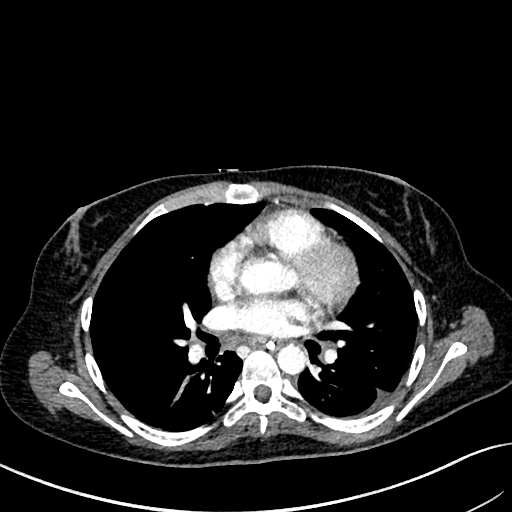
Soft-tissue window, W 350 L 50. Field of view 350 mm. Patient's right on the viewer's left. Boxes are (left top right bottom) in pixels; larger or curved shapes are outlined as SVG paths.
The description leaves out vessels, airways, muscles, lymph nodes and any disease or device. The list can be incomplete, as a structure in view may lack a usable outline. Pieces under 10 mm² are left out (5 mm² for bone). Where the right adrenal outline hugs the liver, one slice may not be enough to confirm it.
Axial CT image, female, 15 years old, contrast given.
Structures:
- Spinal canal: (253 384 271 402)
- Right lung: outline M213 203H261L263 207L240 232L213 253L207 274L211 307L199 322L188 311L184 314L185 324L191 331L185 342L187 358L196 364L205 354V345L196 334L199 329L215 336L224 350L234 352L242 366L223 406L208 421L191 429L168 431L138 419L108 388L90 339L92 304L112 262L147 223L185 206Z
- Left lung: outline M315 208H325L344 216L383 244L403 270L413 295L417 334L408 367L392 391L380 394L368 408L354 415L323 413L302 396L297 385L300 374L311 365L306 341L316 340L320 333L343 326L338 316L359 283L352 251L340 235L313 215Z with a hole M321 340L340 344L337 357L330 364L319 359Z
- Heart: outline M273 204L302 208L335 230L351 248L358 267L357 288L330 321L306 337H258L234 327L217 307L208 284L209 265L214 253L242 231L262 209Z
- Esophagus: (257 338 280 355)
- Right breast: outline M91 204H97L103 214L101 239L93 261L86 273L77 279L69 280L64 277L58 264L57 250L60 236L67 219L79 208Z
- Left breast: outline M377 174L402 180L420 194L438 235V250L434 255L427 253L370 209L366 202V195L374 176Z
- Bones: outline M65 382L73 384L99 412L118 425L125 428L131 433V435H126L108 423L82 399L78 397L67 396L61 393L59 388Z; (81 298 91 330); outline M87 354H89L93 358L99 370L105 390L104 391L97 386L89 374L85 361V357Z; outline M123 415L133 418L152 429L168 433L188 432L198 428L209 429L196 438L185 443L166 446L153 442L137 433L123 420Z; outline M161 204L167 211L153 217L139 229L136 230L148 215Z; outline M254 351H263L268 354L272 358L281 379H286L299 394L300 398L281 390L279 392L288 402L303 411L305 418L302 421L275 410L265 415L267 423L263 432L260 430L261 415L254 411L246 412L230 425L224 424L226 414L245 395L242 392L236 398L227 400L235 384L237 382L240 385L242 384L245 360Z with a hole M260 383L268 385L272 392L269 401L265 404L253 397V389Z; (226 184 257 203); outline M389 406H392L393 408L391 413L384 420L370 429L359 433L333 429L322 422L315 420L312 417L313 415L321 420L325 418L355 420L374 414Z; outline M331 205L337 206L358 217L367 224L378 235L381 240L377 239L353 220L332 208L330 206Z; outline M454 342L462 343L466 347V350L462 354L451 358L445 363L431 386L415 402L405 415L398 420L396 418L399 413L435 377L442 365V362L448 350Z; outline M421 345L424 349L423 362L415 378L410 384H408L407 381L412 361L414 358V354L418 347Z; (414 290 426 324)
- Skin surface: outline M302 165L341 166L394 176L430 197L446 212L470 263L511 295L510 387L405 437L372 449L347 455L215 467L148 465L81 449L34 429L1 399V345L28 303L34 268L42 249L74 212L96 200L157 178L224 169L264 170Z